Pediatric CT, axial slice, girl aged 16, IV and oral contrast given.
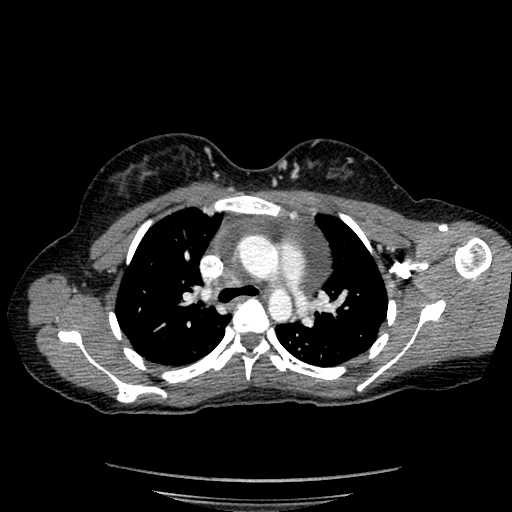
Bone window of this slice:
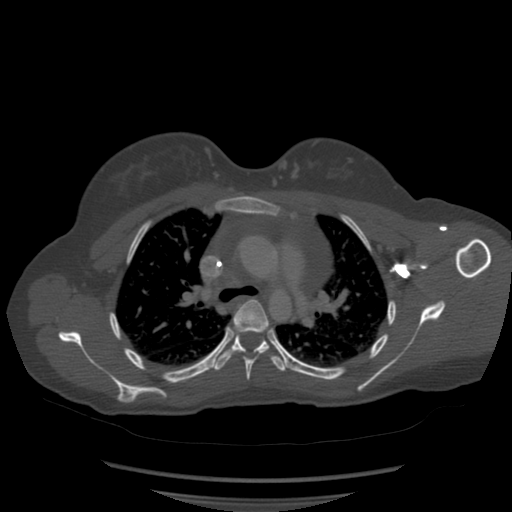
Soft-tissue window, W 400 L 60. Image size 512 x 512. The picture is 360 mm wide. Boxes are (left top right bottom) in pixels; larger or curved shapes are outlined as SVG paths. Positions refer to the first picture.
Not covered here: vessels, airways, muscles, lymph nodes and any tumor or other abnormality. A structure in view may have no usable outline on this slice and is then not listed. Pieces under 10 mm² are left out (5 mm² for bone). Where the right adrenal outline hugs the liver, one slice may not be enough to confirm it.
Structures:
| Structure | Location |
|---|---|
| Spinal canal | (241 333 259 348) |
| Right lung | outline M188 208H195L208 218L219 215L221 219L199 258L200 282L190 285L176 305L197 308L199 304V310L213 309L228 319L223 335L210 351L182 363L154 361L137 349L121 327L116 315L118 294L146 233L161 220Z with a hole M182 227L186 230V241L181 233Z with a hole M186 248L190 250L188 262L183 258Z with a hole M162 321L167 325L154 332L153 328Z; 54.1 cm² |
| Left lung | outline M322 213L337 217L354 232L374 258L387 293L385 319L375 340L363 353L333 366L315 365L299 359L279 341L275 329L279 324L293 322L310 327L316 313H333L340 304L323 289L331 270V257L328 243L316 224V216Z; 42.8 cm² |
| Esophagus | (226 297 245 310) |
| Right breast | outline M165 133H187L207 138L224 155L229 170L219 177L168 189L101 229H85L79 220L80 208L99 170L125 148Z; 38.7 cm² |
| Left breast | outline M309 139L336 140L372 157L411 198V209L400 211L340 195L278 185L272 179L276 163L297 144Z; 29.5 cm² |
| Bones | outline M72 330L79 332L82 340V345L87 354L98 365L115 376L120 381L124 383H130L132 385L157 387L163 390L166 396L163 397L160 394L154 392H144L138 394L133 401H120L117 398L119 389L108 374L91 363L78 345L73 342H63L57 335L60 331Z; outline M110 312L114 314L117 321L121 334L120 339H118L114 335L109 324Z; outline M127 347L133 350L142 359V363L145 368L144 369L137 368L126 357L124 353V348Z; outline M148 221L151 223L141 237L129 262L127 263L126 257L130 244L139 228Z; outline M251 298L261 304L269 322L267 328L273 329L279 343L296 359L321 368L340 366L344 371L335 379L325 380L302 374L288 367L283 371L279 370L270 357L276 355L280 358L281 355L268 339L266 329L262 332L239 331L240 343L245 351L234 352L218 370L210 368L201 374L175 383H171L163 377L167 371L190 366L208 355L223 339L226 328L228 326L234 328L233 317L238 309L237 306Z with a hole M232 338L234 342L229 349L224 351L226 344Z; (214 195 280 215); (243 356 257 379); (254 339 269 354); outline M341 214L349 216L358 225L365 234L371 247V251L367 248L359 236L343 221L340 216Z; outline M439 300L444 301L445 307L438 319L436 321L428 320L424 322L417 331L413 342L395 362L361 390H358L357 387L360 384L371 377L382 366L392 360L404 349L416 330L421 311L426 305L435 303Z; outline M385 333L388 336L386 344L376 356L371 358L369 356L371 347L376 340Z; (387 300 396 325); (453 237 492 279) |
| Skin surface | outline M166 133L201 136L236 164L246 168L267 166L306 140H337L374 158L412 196L441 200L473 210L508 230L511 240L510 296L497 339L481 374L473 381L449 389H407L350 405L260 403L209 407L181 415L104 413L68 399L36 380L20 354L8 317L10 299L20 277L45 247L71 228L88 185L108 160L140 140Z |